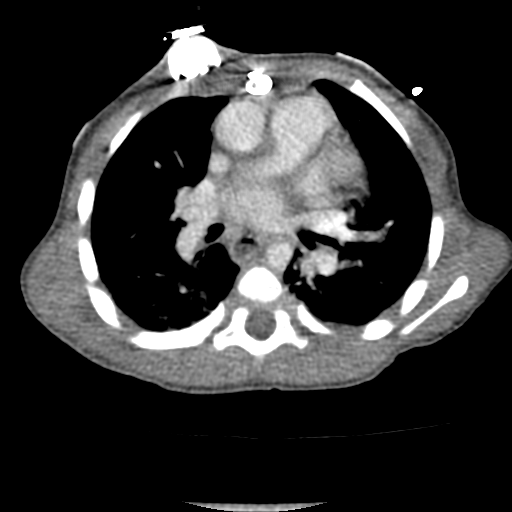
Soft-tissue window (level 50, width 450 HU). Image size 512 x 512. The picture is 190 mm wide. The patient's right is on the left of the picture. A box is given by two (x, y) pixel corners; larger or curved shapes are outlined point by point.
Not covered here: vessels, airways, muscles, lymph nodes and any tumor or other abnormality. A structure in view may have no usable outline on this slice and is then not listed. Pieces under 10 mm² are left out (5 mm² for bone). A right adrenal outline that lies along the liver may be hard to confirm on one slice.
Axial CT image, boy, younger than 2 years, with intravenous and oral contrast.
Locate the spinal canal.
At (246, 309)-(275, 339).
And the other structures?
Right lung: outline (190, 96) (221, 96) (225, 102) (209, 126) (211, 139) (204, 175) (192, 185) (178, 187) (171, 199) (173, 210) (168, 218) (182, 223) (173, 247) (179, 258) (195, 269) (207, 249) (219, 244) (237, 267) (237, 272) (226, 295) (202, 316) (180, 326) (152, 329) (126, 313) (103, 281) (92, 242) (92, 216) (101, 177) (132, 130) (169, 101) with a hole (183, 275) (193, 289) (191, 298) (176, 289) (175, 282)
Heart: outline (304, 92) (317, 94) (327, 101) (364, 165) (364, 196) (341, 232) (331, 235) (307, 228) (260, 231) (224, 220) (206, 221) (194, 216) (189, 208) (189, 197) (208, 171) (212, 127) (220, 111) (244, 96)
Esophagus: (229, 232)-(264, 264)
Left lung: outline (321, 79) (332, 81) (359, 97) (390, 125) (420, 169) (430, 199) (428, 241) (418, 271) (394, 302) (362, 324) (318, 317) (284, 279) (284, 273) (290, 267) (310, 285) (318, 276) (331, 276) (352, 263) (340, 258) (332, 246) (318, 240) (307, 246) (300, 237) (302, 232) (326, 236) (341, 243) (372, 241) (383, 235) (379, 230) (365, 230) (357, 226) (354, 204) (369, 191) (368, 174) (358, 149) (331, 103) (315, 86) (315, 82)
Bones: (77, 181)-(94, 223); outline (82, 239) (89, 244) (96, 265) (97, 275) (92, 286) (105, 293) (111, 300) (114, 306) (115, 315) (118, 323) (115, 326) (106, 322) (99, 315) (91, 301) (91, 297) (88, 291) (88, 280) (82, 271) (79, 258) (78, 245); outline (135, 114) (138, 115) (138, 119) (122, 141) (114, 150) (112, 150) (112, 139) (127, 120); outline (221, 303) (224, 308) (224, 315) (222, 319) (214, 326) (208, 335) (196, 345) (168, 349) (152, 349) (143, 347) (134, 341) (137, 336) (146, 332) (162, 333) (180, 331) (190, 328) (207, 318); outline (240, 307) (248, 312) (244, 322) (244, 330) (255, 340) (265, 341) (274, 332) (276, 328) (275, 313) (278, 310) (282, 310) (289, 316) (290, 325) (295, 331) (296, 337) (305, 339) (307, 343) (300, 348) (292, 341) (284, 342) (265, 353) (261, 359) (256, 358) (254, 354) (237, 344) (229, 345) (219, 350) (216, 349) (213, 345) (214, 336) (230, 324) (234, 311); (238, 268)-(281, 302); (297, 305)-(326, 333); outline (357, 79) (379, 98) (397, 118) (406, 132) (406, 138) (403, 137) (368, 101) (350, 89) (350, 87); (363, 320)-(391, 339); (401, 280)-(426, 313); outline (460, 276) (465, 276) (468, 281) (467, 288) (461, 296) (450, 300) (440, 306) (409, 332) (402, 332) (402, 330) (406, 326) (431, 309) (444, 296) (449, 288); (429, 218)-(443, 267)
Skin surface: outline (189, 30) (246, 51) (345, 55) (379, 72) (418, 104) (441, 129) (453, 153) (461, 192) (469, 207) (488, 223) (510, 234) (510, 277) (449, 334) (404, 354) (366, 381) (339, 388) (182, 393) (98, 365) (58, 339) (43, 326) (26, 303) (22, 272) (56, 210) (74, 142) (94, 115) (147, 71) (176, 36)